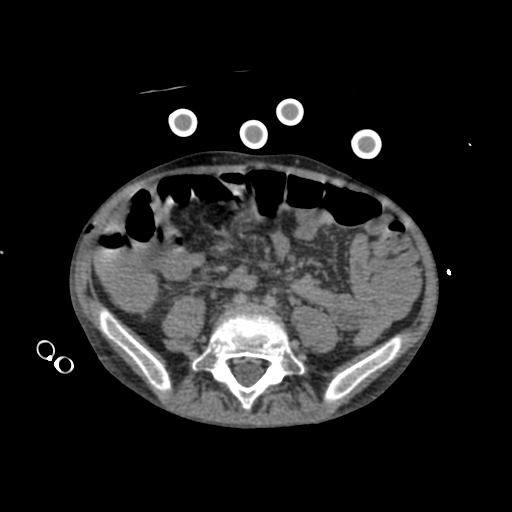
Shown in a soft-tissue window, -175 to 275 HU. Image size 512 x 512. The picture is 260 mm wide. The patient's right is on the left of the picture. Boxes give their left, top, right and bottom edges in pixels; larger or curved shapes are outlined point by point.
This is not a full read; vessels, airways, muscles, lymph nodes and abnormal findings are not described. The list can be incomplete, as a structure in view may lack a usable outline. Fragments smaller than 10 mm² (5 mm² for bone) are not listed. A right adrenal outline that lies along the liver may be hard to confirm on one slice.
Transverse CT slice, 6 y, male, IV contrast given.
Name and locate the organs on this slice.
Large intestine: outline (239, 166) (280, 168) (366, 190) (385, 203) (386, 212) (360, 227) (348, 227) (313, 213) (285, 213) (274, 223) (261, 224) (240, 209) (197, 205) (177, 209) (167, 221) (178, 243) (159, 272) (153, 304) (140, 316) (128, 315) (115, 308) (92, 271) (90, 257) (102, 232) (125, 199) (152, 178) (176, 169); outline (375, 321) (383, 321) (387, 323) (388, 326) (371, 343) (365, 345) (358, 345) (355, 341) (359, 332) (365, 326). Small intestine: outline (179, 246) (184, 247) (189, 252) (200, 252) (204, 254) (204, 261) (201, 265) (194, 267) (191, 270) (190, 275) (185, 279) (166, 281) (161, 276) (162, 270) (173, 251); outline (242, 265) (245, 265) (248, 271) (257, 277) (255, 286) (248, 291) (223, 287) (222, 284) (226, 277) (233, 270); outline (278, 227) (280, 227) (283, 230) (289, 240) (289, 248) (287, 254) (283, 261) (281, 262) (277, 259) (276, 252) (271, 240) (272, 233); outline (386, 214) (397, 216) (407, 228) (419, 257) (416, 264) (423, 275) (421, 291) (402, 317) (394, 320) (377, 318) (356, 329) (343, 331) (323, 306) (290, 288) (309, 274) (324, 290) (352, 296) (349, 281) (351, 242) (361, 229); outline (299, 214) (322, 217) (325, 218) (329, 223) (321, 224) (315, 230) (311, 240) (297, 238) (294, 237) (293, 234) (298, 224) (296, 216). The skeleton is at outline (102, 311) (106, 311) (118, 321) (121, 327) (161, 364) (169, 381) (169, 387) (165, 391) (155, 388) (145, 374) (132, 361) (128, 353) (117, 342) (104, 333) (99, 320) (99, 316); outline (236, 316) (261, 316) (278, 325) (286, 336) (289, 349) (305, 370) (301, 375) (288, 372) (279, 382) (269, 384) (253, 399) (248, 408) (243, 406) (225, 382) (216, 379) (209, 371) (195, 371) (193, 363) (195, 358) (204, 353) (218, 328) (229, 318) with a hole (243, 355) (260, 357) (270, 362) (265, 373) (247, 388) (235, 379) (225, 362) (228, 358); outline (396, 337) (399, 338) (400, 343) (397, 352) (391, 359) (361, 379) (342, 396) (331, 400) (327, 399) (326, 392) (338, 374) (371, 355) (391, 339). Outer skin contour: outline (224, 150) (245, 152) (250, 156) (270, 153) (296, 155) (320, 162) (386, 197) (417, 226) (427, 241) (438, 275) (438, 298) (433, 320) (402, 373) (384, 392) (362, 407) (327, 421) (286, 427) (233, 428) (201, 423) (170, 413) (125, 386) (105, 368) (88, 341) (72, 305) (69, 277) (74, 249) (95, 211) (118, 189) (150, 170) (195, 152).